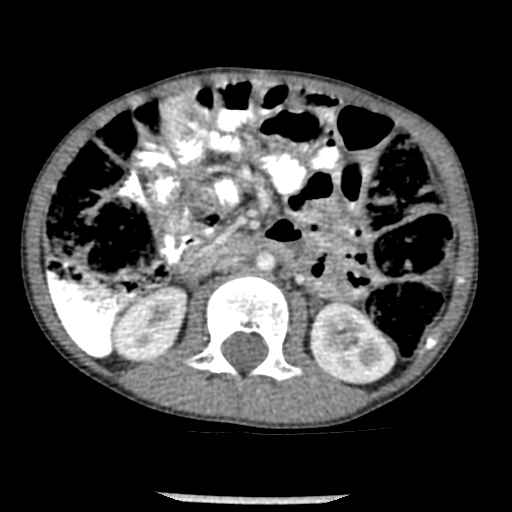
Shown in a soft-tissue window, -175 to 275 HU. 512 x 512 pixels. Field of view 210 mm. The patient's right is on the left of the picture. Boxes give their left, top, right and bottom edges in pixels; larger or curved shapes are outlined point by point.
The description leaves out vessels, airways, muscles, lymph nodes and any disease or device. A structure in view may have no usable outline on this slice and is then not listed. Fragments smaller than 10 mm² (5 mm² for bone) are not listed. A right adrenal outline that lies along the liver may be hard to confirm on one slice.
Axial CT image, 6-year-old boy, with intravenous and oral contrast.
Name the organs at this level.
Spinal canal, duodenum, small intestine, large intestine, right kidney and left kidney.
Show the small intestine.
Outline (249, 77) (270, 78) (345, 96) (384, 112) (396, 123) (395, 129) (374, 152) (360, 193) (360, 218) (374, 282) (356, 302) (319, 295) (301, 277) (297, 268) (308, 250) (307, 235) (285, 210) (282, 196) (274, 184) (252, 167) (235, 164) (223, 167) (242, 185) (244, 196) (209, 239) (182, 254) (183, 272) (179, 275) (160, 246) (158, 232) (146, 207) (136, 199) (116, 192) (118, 184) (130, 170) (141, 138) (145, 135) (157, 138) (163, 133) (164, 98) (167, 95) (223, 80).
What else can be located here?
Spinal canal: left=223, top=333, right=265, bottom=370
Duodenum: outline (282, 216) (294, 221) (305, 237) (304, 252) (296, 265) (287, 266) (263, 247) (247, 257) (221, 255) (216, 259) (211, 270) (200, 275) (191, 275) (186, 270) (183, 261) (184, 256) (192, 248) (200, 245) (217, 247) (229, 244) (263, 230)
Large intestine: outline (158, 95) (162, 100) (161, 133) (157, 136) (139, 128) (139, 140) (128, 158) (127, 170) (112, 193) (144, 207) (154, 229) (157, 249) (173, 268) (174, 275) (166, 283) (138, 295) (119, 312) (112, 330) (111, 354) (103, 358) (94, 357) (72, 342) (52, 304) (43, 267) (44, 217) (58, 177) (75, 150) (120, 110); outline (400, 130) (409, 133) (426, 156) (443, 192) (455, 230) (447, 303) (430, 326) (417, 353) (408, 362) (398, 358) (393, 344) (360, 306) (364, 294) (378, 281) (372, 264) (370, 239) (362, 218) (364, 187) (377, 152)
Right kidney: outline (171, 286) (185, 291) (186, 307) (179, 331) (170, 347) (161, 355) (148, 360) (136, 361) (123, 357) (114, 344) (114, 331) (121, 316) (144, 296)
Left kidney: outline (332, 303) (346, 303) (356, 308) (390, 346) (395, 360) (386, 374) (374, 381) (354, 383) (332, 375) (318, 363) (311, 348) (311, 329) (319, 311)
Skeleton: outline (246, 276) (271, 283) (281, 292) (288, 314) (281, 351) (287, 364) (299, 368) (299, 374) (280, 380) (265, 374) (254, 374) (252, 372) (269, 352) (263, 336) (254, 330) (234, 331) (220, 345) (221, 354) (234, 369) (234, 374) (200, 369) (189, 364) (188, 361) (200, 354) (211, 340) (207, 325) (210, 297) (226, 282); left=426, top=338, right=435, bottom=347
Outer skin contour: outline (207, 68) (301, 72) (350, 84) (427, 120) (447, 139) (461, 163) (475, 210) (479, 245) (477, 284) (467, 317) (444, 354) (415, 385) (353, 421) (313, 429) (263, 429) (185, 419) (150, 409) (109, 389) (71, 364) (51, 344) (32, 313) (21, 272) (21, 230) (30, 192) (49, 156) (75, 126) (102, 108) (164, 78)